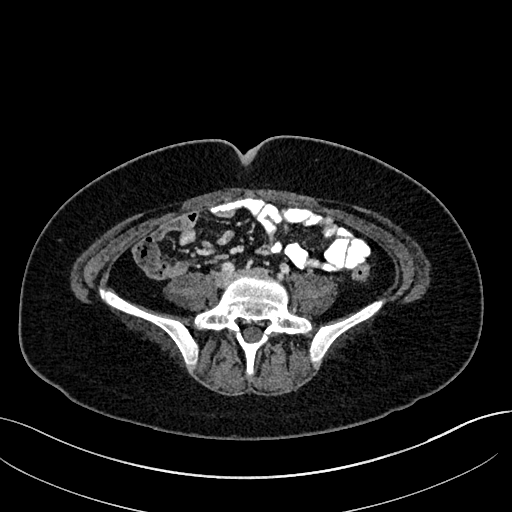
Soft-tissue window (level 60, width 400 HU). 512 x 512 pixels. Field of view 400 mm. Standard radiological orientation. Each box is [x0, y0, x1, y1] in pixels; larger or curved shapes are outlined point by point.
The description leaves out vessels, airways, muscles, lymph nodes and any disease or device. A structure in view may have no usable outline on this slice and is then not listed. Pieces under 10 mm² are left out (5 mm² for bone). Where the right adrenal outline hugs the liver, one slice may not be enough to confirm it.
Axial CT, boy aged 16, with contrast.
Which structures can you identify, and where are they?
| Label | Position |
|---|---|
| Small intestine | outline 191,211 197,211 198,213 194,225 196,236 194,241 180,245 179,239 181,233 178,230 171,230 156,243 161,255 167,260 170,266 180,260 186,261 188,264 186,272 161,280 148,277 136,264 132,256 132,246 162,224; outline 246,198 263,200 279,210 296,208 329,216 334,224 363,239 370,248 369,256 349,269 300,269 284,253 287,244 295,242 309,257 325,262 324,252 336,238 334,235 324,237 323,228 319,224 304,226 301,222 292,223 287,233 284,233 281,223 277,225 275,237 282,245 278,253 256,254 255,250 268,243 268,234 247,208 239,208 231,217 216,216 209,211 213,206; [216, 230, 234, 245] |
| Large intestine | [192, 258, 197, 263]; [351, 263, 369, 281] |
| Bones | outline 101,290 114,294 125,302 144,312 158,317 178,321 187,330 196,345 197,361 194,364 187,363 175,341 163,328 148,319 129,313 110,304 105,298 102,297 100,292; outline 242,277 278,284 287,297 287,311 294,316 304,318 311,326 303,332 272,331 267,334 266,340 255,351 251,373 247,371 246,354 236,337 235,330 226,326 220,329 201,327 195,322 199,314 213,309 220,302 230,284 with a hole 238,316 247,320 268,318 272,322 258,342 246,343 234,322; outline 377,302 381,302 381,304 372,314 340,333 331,342 319,359 315,361 312,359 310,351 312,342 316,334 322,327 343,321 364,308 |
| Skin surface | outline 276,136 316,138 368,154 424,186 459,225 479,269 483,318 471,358 440,391 372,423 343,431 278,441 216,441 172,435 99,415 71,401 32,370 24,358 18,337 24,272 44,227 71,196 113,168 165,146 213,139 247,150 |